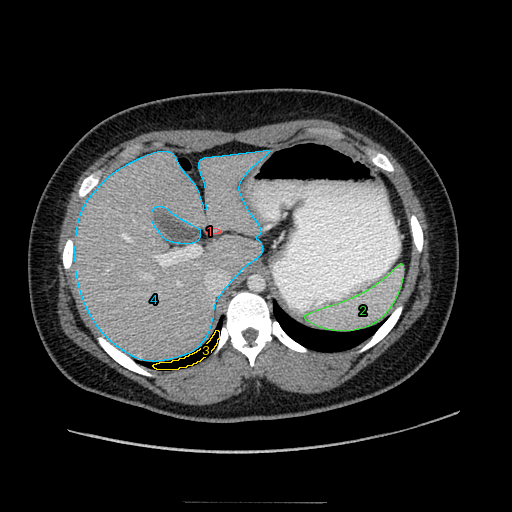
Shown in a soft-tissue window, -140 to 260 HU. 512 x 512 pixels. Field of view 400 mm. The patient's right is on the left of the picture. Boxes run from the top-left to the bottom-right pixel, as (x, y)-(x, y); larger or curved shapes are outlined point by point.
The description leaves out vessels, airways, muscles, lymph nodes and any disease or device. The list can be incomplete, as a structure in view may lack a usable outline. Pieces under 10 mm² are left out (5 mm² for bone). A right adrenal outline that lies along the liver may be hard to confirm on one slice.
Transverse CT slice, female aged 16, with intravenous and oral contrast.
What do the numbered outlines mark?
1: duodenum
2: spleen
3: right lung
4: liver
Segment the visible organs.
[{"structure": "liver", "location": ["outline (263, 150) (270, 151) (246, 173) (238, 187) (247, 209) (260, 227) (261, 232) (256, 238) (261, 242) (262, 252) (218, 297) (204, 340) (189, 353) (156, 361) (139, 359) (116, 346) (88, 313) (76, 278) (76, 227) (86, 200) (119, 168) (147, 154) (168, 151) (173, 153) (195, 184) (205, 209) (205, 188) (198, 168) (199, 160) with a hole (157, 206) (166, 208) (199, 229) (199, 238) (191, 243) (164, 238) (151, 220) (151, 212)"], "area": "170.8 cm²"},
{"structure": "right lung", "location": ["outline (215, 330) (219, 331) (219, 338) (217, 340) (217, 343) (211, 352) (200, 361) (192, 365) (188, 365) (186, 367) (180, 367) (178, 369) (156, 369) (152, 366) (153, 364) (159, 362) (170, 362) (172, 360) (177, 360) (179, 358) (183, 358) (195, 352) (210, 339)"], "area": "4.5 cm²"},
{"structure": "gallbladder", "location": ["outline (157, 207) (166, 209) (180, 220) (199, 230) (198, 238) (191, 242) (179, 242) (164, 237) (155, 226) (152, 220) (152, 212)"], "area": "6.3 cm²"},
{"structure": "large intestine", "location": ["(179, 157)-(192, 173)"]},
{"structure": "duodenum", "location": ["(205, 227)-(221, 234)"]},
{"structure": "stomach", "location": ["outline (310, 140) (329, 144) (350, 154) (377, 174) (387, 193) (401, 250) (393, 266) (365, 289) (333, 303) (296, 312) (280, 295) (269, 265) (270, 257) (289, 235) (294, 208) (289, 208) (271, 223) (263, 222) (251, 211) (241, 189) (252, 171) (272, 152)"], "area": "112.3 cm²"},
{"structure": "spinal canal", "location": ["outline (249, 328) (257, 331) (257, 335) (252, 341) (245, 339) (242, 335) (243, 331)"]},
{"structure": "left lung", "location": ["outline (275, 306) (278, 306) (294, 321) (313, 330) (323, 330) (325, 332) (355, 332) (372, 327) (375, 329) (368, 337) (352, 347) (339, 351) (320, 351) (306, 347) (293, 339) (282, 328) (280, 322) (276, 318) (274, 314)"], "area": "10.6 cm²"},
{"structure": "spleen", "location": ["outline (400, 263) (404, 269) (398, 294) (386, 313) (371, 325) (353, 330) (332, 330) (317, 326) (304, 318) (304, 315) (310, 312) (336, 304) (367, 290)"], "area": "17.6 cm²"},
{"structure": "bones", "location": ["outline (68, 240) (70, 240) (73, 245) (72, 261) (68, 267) (65, 267) (63, 262) (63, 251)", "outline (91, 175) (93, 178) (97, 179) (97, 183) (85, 195) (81, 196) (79, 193) (81, 185) (83, 181)", "outline (100, 338) (103, 338) (116, 349) (125, 354) (137, 366) (146, 371) (149, 375) (145, 375) (128, 369) (117, 362) (102, 347) (99, 342)", "outline (243, 292) (260, 297) (268, 308) (271, 322) (276, 322) (284, 333) (303, 347) (304, 350) (300, 352) (291, 349) (281, 342) (276, 335) (271, 333) (271, 339) (264, 343) (254, 359) (254, 364) (250, 365) (247, 356) (234, 347) (229, 334) (225, 342) (219, 347) (222, 329) (228, 321) (228, 306) (239, 293) with a hole (248, 327) (253, 327) (259, 332) (256, 339) (258, 345) (252, 348) (244, 346) (245, 340) (241, 335) (241, 332)", "outline (398, 308) (401, 308) (401, 311) (392, 328) (379, 341) (370, 347) (361, 350) (372, 339) (379, 328) (392, 313)", "outline (378, 154) (381, 154) (386, 157) (393, 168) (392, 170) (390, 171) (384, 169) (374, 163) (372, 159)", "outline (412, 216) (415, 216) (422, 232) (423, 243) (420, 250) (417, 248) (413, 239) (411, 229)"]},
{"structure": "skin surface", "location": ["outline (263, 88) (321, 90) (363, 102) (391, 119) (420, 148) (437, 172) (453, 209) (459, 266) (451, 311) (435, 349) (411, 376) (378, 395) (337, 409) (286, 419) (238, 423) (187, 421) (121, 403) (79, 387) (60, 371) (46, 351) (30, 305) (30, 231) (50, 178) (88, 131) (118, 112) (146, 102) (187, 94)"]}]